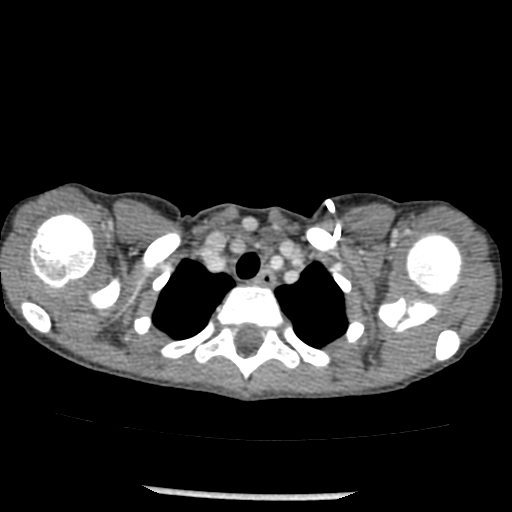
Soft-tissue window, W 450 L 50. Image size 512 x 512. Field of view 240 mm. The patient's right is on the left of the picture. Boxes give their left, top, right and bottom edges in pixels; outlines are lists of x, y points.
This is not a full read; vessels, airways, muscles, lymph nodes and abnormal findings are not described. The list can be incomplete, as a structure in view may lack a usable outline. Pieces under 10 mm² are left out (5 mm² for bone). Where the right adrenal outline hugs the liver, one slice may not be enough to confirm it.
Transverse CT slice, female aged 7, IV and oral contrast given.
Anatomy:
[{"structure": "right lung", "location": ["outline (184, 259) (198, 262) (213, 274) (228, 275) (234, 285) (223, 296) (200, 331) (190, 337) (176, 339) (158, 328) (152, 316) (161, 291)"], "area": "area 8.9 cm²"},
{"structure": "vertebral canal", "location": ["left=236, top=325, right=260, bottom=353"]},
{"structure": "esophagus", "location": ["left=254, top=269, right=276, bottom=286"]},
{"structure": "left lung", "location": ["outline (313, 262) (320, 263) (340, 289) (347, 320) (345, 331) (321, 347) (309, 345) (296, 334) (291, 320) (282, 310) (275, 294) (279, 286) (296, 282) (304, 269)"], "area": "area 8.8 cm²"},
{"structure": "bone", "location": ["left=22, top=302, right=50, bottom=332", "outline (63, 214) (78, 218) (90, 229) (95, 254) (91, 266) (82, 276) (69, 279) (60, 287) (52, 287) (35, 273) (30, 259) (31, 246) (42, 224) (52, 217)", "left=90, top=280, right=119, bottom=308", "left=134, top=316, right=150, bottom=334", "outline (169, 233) (175, 233) (178, 235) (178, 245) (170, 254) (167, 255) (151, 269) (147, 269) (144, 266) (143, 260) (146, 250) (155, 240)", "left=152, top=272, right=169, bottom=290", "outline (210, 323) (213, 325) (213, 331) (201, 343) (205, 344) (224, 328) (228, 328) (232, 332) (234, 331) (232, 340) (236, 353) (244, 359) (257, 353) (264, 341) (264, 336) (270, 329) (276, 333) (283, 344) (297, 353) (284, 335) (288, 327) (304, 344) (322, 351) (329, 359) (324, 366) (315, 366) (305, 361) (298, 353) (298, 364) (290, 368) (280, 360) (270, 358) (246, 377) (229, 358) (222, 355) (215, 355) (204, 362) (199, 362) (195, 357) (195, 347) (177, 358) (167, 357) (162, 353) (162, 349) (169, 343) (192, 338)", "left=218, top=286, right=282, bottom=326", "left=306, top=227, right=333, bottom=251", "left=333, top=272, right=351, bottom=292", "left=346, top=321, right=363, bottom=342", "left=379, top=298, right=437, bottom=331", "left=407, top=234, right=461, bottom=293", "left=435, top=330, right=459, bottom=360"]},
{"structure": "body surface (skin)", "location": ["outline (67, 184) (105, 192) (150, 194) (187, 211) (234, 204) (307, 212) (330, 198) (350, 193) (370, 193) (396, 200) (444, 202) (469, 216) (492, 238) (502, 273) (499, 306) (487, 331) (456, 361) (419, 381) (385, 393) (240, 400) (103, 373) (74, 363) (40, 344) (14, 320) (1, 301) (1, 220) (26, 198)"]}]